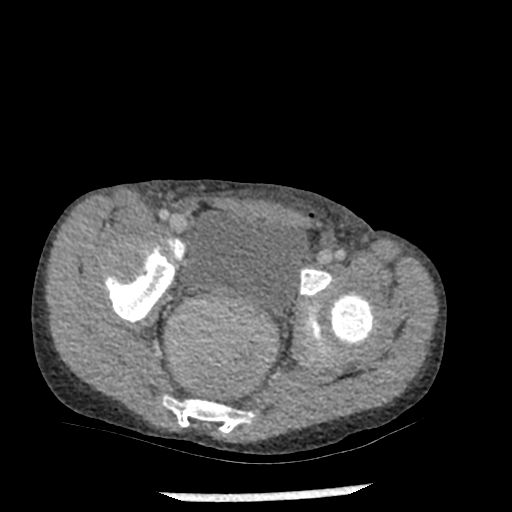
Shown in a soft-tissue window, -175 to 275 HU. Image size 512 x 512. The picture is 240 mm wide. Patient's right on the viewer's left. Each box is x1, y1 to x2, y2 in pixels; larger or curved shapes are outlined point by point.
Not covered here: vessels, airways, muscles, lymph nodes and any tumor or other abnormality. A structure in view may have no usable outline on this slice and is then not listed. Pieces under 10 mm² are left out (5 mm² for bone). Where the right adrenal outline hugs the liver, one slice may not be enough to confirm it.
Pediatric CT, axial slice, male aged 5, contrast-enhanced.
Structures:
- Rectum: outline [203, 293, 226, 294, 247, 302, 266, 312, 277, 327, 279, 345, 275, 359, 262, 380, 239, 397, 210, 398, 191, 393, 177, 383, 166, 362, 164, 331, 170, 315, 181, 303]
- Urinary bladder: outline [209, 211, 293, 226, 305, 233, 307, 242, 297, 271, 294, 297, 289, 305, 280, 309, 269, 308, 232, 293, 191, 288, 182, 282, 182, 268, 189, 253, 196, 220]
- Left femoral head: x1=331 y1=295 x2=371 y2=341
- Other bones: outline [156, 248, 173, 266, 174, 273, 172, 279, 142, 318, 135, 321, 124, 319, 113, 308, 106, 280, 110, 277, 120, 284, 128, 284, 133, 282, 138, 276, 145, 275, 147, 273, 145, 262]; outline [165, 396, 179, 403, 183, 403, 187, 400, 202, 400, 212, 402, 239, 411, 249, 411, 253, 415, 249, 422, 240, 422, 227, 433, 220, 429, 220, 427, 225, 423, 222, 420, 200, 419, 189, 415, 186, 418, 188, 425, 182, 426, 178, 423, 176, 414, 163, 403]; x1=169 y1=240 x2=183 y2=258; x1=300 y1=269 x2=331 y2=295; x1=309 y1=318 x2=319 y2=338
- Outer skin contour: outline [158, 179, 270, 183, 306, 190, 340, 204, 376, 228, 396, 234, 419, 248, 435, 267, 446, 301, 441, 361, 423, 396, 404, 413, 380, 427, 320, 449, 277, 456, 227, 453, 152, 437, 92, 419, 65, 405, 51, 390, 40, 370, 32, 337, 32, 292, 44, 244, 61, 214, 84, 194, 108, 186]